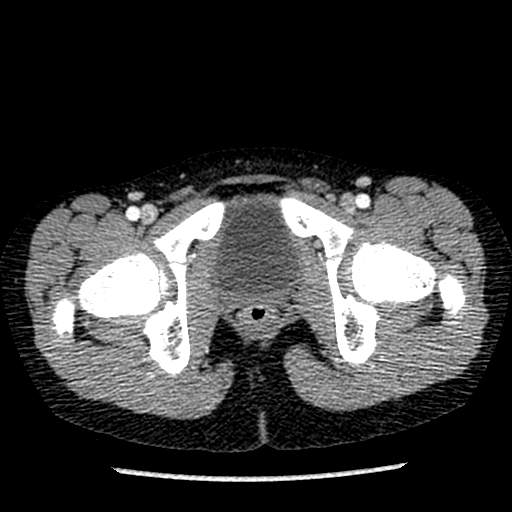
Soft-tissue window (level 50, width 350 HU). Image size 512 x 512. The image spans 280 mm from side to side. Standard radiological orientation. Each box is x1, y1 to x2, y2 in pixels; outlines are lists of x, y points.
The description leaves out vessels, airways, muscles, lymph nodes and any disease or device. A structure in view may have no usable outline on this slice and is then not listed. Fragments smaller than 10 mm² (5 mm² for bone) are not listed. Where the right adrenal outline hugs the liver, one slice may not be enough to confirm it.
Transverse CT slice, boy, 12 years old, with intravenous and oral contrast.
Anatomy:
- Urinary bladder: outline [246, 195, 268, 195, 279, 200, 287, 228, 299, 249, 303, 275, 292, 289, 281, 295, 230, 298, 219, 293, 212, 284, 210, 259, 224, 223, 228, 202, 236, 196]
- Rectum: x1=237 y1=302 x2=278 y2=342
- Right proximal femur: x1=52 y1=298 x2=74 y2=335; outline [135, 253, 141, 253, 151, 260, 165, 278, 166, 283, 159, 303, 149, 310, 131, 314, 99, 316, 86, 311, 79, 295, 82, 285, 106, 266]
- Left proximal femur: outline [368, 244, 395, 246, 427, 262, 435, 278, 431, 290, 425, 296, 415, 300, 387, 299, 374, 302, 362, 297, 354, 284, 353, 263, 360, 249]; x1=439 y1=276 x2=463 y2=313
- Other bones: outline [213, 203, 223, 205, 217, 231, 207, 240, 194, 238, 188, 244, 185, 261, 182, 263, 186, 268, 186, 321, 190, 354, 186, 365, 179, 372, 172, 374, 151, 357, 150, 339, 143, 331, 146, 321, 152, 315, 163, 310, 168, 301, 175, 304, 178, 298, 178, 286, 169, 265, 171, 263, 154, 242, 194, 213]; outline [285, 198, 296, 199, 352, 230, 341, 254, 329, 258, 341, 258, 336, 268, 336, 281, 342, 297, 344, 299, 350, 295, 376, 312, 379, 317, 375, 323, 376, 344, 362, 363, 345, 360, 337, 346, 333, 301, 325, 263, 329, 258, 326, 256, 323, 242, 315, 234, 302, 237, 292, 231, 282, 211, 281, 201]
- Skin surface: outline [248, 147, 295, 148, 375, 168, 441, 176, 466, 186, 489, 207, 510, 238, 510, 298, 485, 368, 460, 406, 412, 429, 358, 443, 298, 451, 261, 449, 241, 453, 177, 451, 138, 445, 78, 427, 49, 406, 26, 368, 1, 299, 1, 246, 18, 223, 40, 203, 66, 192, 123, 182, 206, 152]